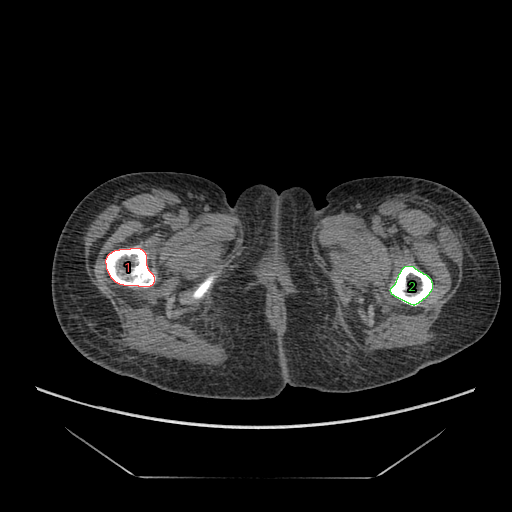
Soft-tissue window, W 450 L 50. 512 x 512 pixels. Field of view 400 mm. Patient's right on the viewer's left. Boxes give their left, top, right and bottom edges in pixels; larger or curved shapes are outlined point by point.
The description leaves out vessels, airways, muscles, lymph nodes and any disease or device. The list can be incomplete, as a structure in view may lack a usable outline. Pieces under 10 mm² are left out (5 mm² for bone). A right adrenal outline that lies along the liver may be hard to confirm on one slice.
Transverse CT slice, girl, 15 years old.
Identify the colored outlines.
1: right proximal femur
2: left proximal femur
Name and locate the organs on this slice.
Right proximal femur: left=105, top=248, right=154, bottom=286. Left proximal femur: left=389, top=266, right=432, bottom=305. The other bones are at left=194, top=279, right=211, bottom=297. Skin surface: outline (139, 172) (176, 172) (197, 176) (215, 184) (232, 200) (257, 185) (274, 190) (300, 188) (317, 204) (321, 204) (341, 184) (363, 178) (403, 176) (435, 182) (464, 198) (487, 230) (499, 268) (497, 311) (481, 337) (455, 355) (400, 381) (363, 391) (334, 393) (291, 386) (265, 399) (213, 399) (165, 391) (119, 375) (85, 357) (64, 333) (52, 298) (52, 267) (60, 235) (80, 202) (105, 182).